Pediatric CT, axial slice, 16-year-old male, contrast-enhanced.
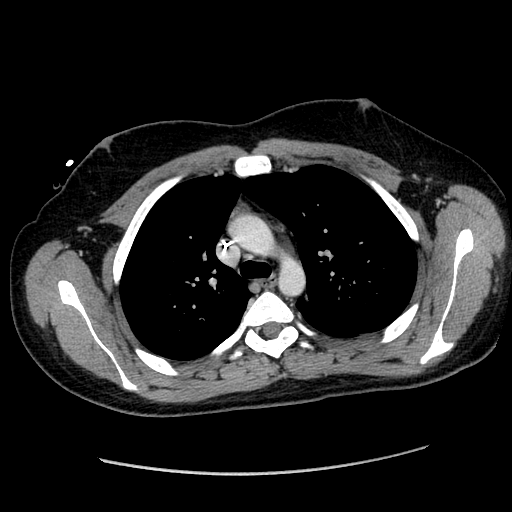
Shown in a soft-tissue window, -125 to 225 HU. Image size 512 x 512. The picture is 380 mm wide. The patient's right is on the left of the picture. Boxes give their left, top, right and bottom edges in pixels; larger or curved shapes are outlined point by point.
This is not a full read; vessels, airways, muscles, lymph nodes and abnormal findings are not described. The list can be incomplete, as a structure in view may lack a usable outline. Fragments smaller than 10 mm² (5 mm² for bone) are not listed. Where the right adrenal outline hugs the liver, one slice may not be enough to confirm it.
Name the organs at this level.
Vertebral canal, right lung, left lung and esophagus.
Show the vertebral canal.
At left=263, top=322, right=279, bottom=337.
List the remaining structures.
- Right lung: outline (220, 176) (237, 178) (239, 194) (215, 243) (215, 256) (243, 279) (249, 297) (237, 326) (220, 343) (198, 357) (173, 359) (148, 348) (132, 330) (120, 296) (122, 273) (140, 227) (166, 193) (195, 178) with a hole (205, 249) (208, 259) (203, 262) (201, 253) with a hole (214, 268) (217, 270) (214, 276) (218, 279) (215, 291) (206, 281) with a hole (196, 275) (200, 280) (194, 288) (183, 282) (185, 279) (192, 281)
- Left lung: outline (318, 165) (340, 170) (364, 184) (396, 218) (413, 246) (415, 282) (409, 300) (393, 320) (374, 331) (357, 331) (350, 337) (339, 337) (308, 322) (297, 305) (300, 300) (310, 300) (306, 272) (294, 232) (242, 192) (246, 180) (253, 176) (293, 174) with a hole (319, 249) (329, 249) (334, 257) (329, 262) (325, 257) (320, 258) (317, 255) with a hole (332, 269) (336, 273) (330, 282) (329, 272)
- Esophagus: left=261, top=275, right=277, bottom=289
- Bone: outline (61, 280) (69, 282) (74, 287) (78, 299) (83, 306) (86, 315) (90, 321) (94, 333) (105, 347) (111, 352) (115, 362) (95, 340) (82, 314) (72, 305) (65, 304) (62, 302) (58, 289) (58, 283); outline (175, 178) (178, 178) (178, 180) (153, 203) (145, 214) (133, 238) (121, 269) (120, 275) (118, 279) (114, 279) (113, 264) (116, 253) (139, 207) (156, 188) (163, 183); outline (117, 364) (126, 378) (136, 387) (135, 389) (129, 389) (124, 387) (120, 373) (116, 366); outline (137, 350) (141, 350) (163, 359) (175, 373) (172, 375) (168, 375) (151, 368) (140, 358) (136, 351); outline (266, 292) (275, 295) (281, 300) (291, 312) (291, 320) (279, 322) (269, 320) (259, 325) (246, 325) (235, 342) (220, 352) (215, 351) (219, 345) (235, 333) (244, 323) (244, 317) (252, 305) (261, 295); left=235, top=352, right=240, bottom=355; left=236, top=156, right=270, bottom=175; outline (289, 326) (293, 327) (297, 331) (297, 337) (277, 357) (263, 351) (256, 351) (250, 347) (245, 341) (246, 335) (249, 330) (252, 330) (263, 340) (267, 341) (275, 339) (284, 328); left=299, top=324, right=311, bottom=334; left=302, top=343, right=307, bottom=346; outline (372, 183) (377, 184) (385, 190) (405, 210) (415, 224) (418, 236) (416, 239) (409, 235) (406, 228) (378, 193); outline (415, 305) (417, 307) (416, 311) (407, 327) (398, 336) (390, 341) (385, 342) (383, 340) (387, 328) (396, 319); outline (440, 324) (441, 336) (443, 341) (445, 343) (450, 343) (452, 345) (447, 350) (429, 358) (424, 363) (422, 363) (421, 358) (430, 348) (434, 335); outline (464, 229) (468, 229) (472, 234) (473, 247) (470, 251) (465, 253) (459, 261) (455, 274) (453, 297) (449, 309) (443, 320) (442, 318) (448, 305) (450, 292) (454, 282) (454, 259) (456, 240) (460, 232)
- Body surface (skin): outline (354, 98) (369, 100) (464, 153) (489, 174) (503, 195) (510, 218) (510, 293) (495, 343) (483, 359) (444, 379) (409, 389) (370, 391) (293, 405) (178, 417) (145, 417) (102, 407) (64, 389) (39, 367) (22, 343) (12, 317) (12, 249) (20, 231) (52, 196) (72, 167) (100, 141) (117, 132) (152, 122) (195, 120) (241, 124) (301, 102)